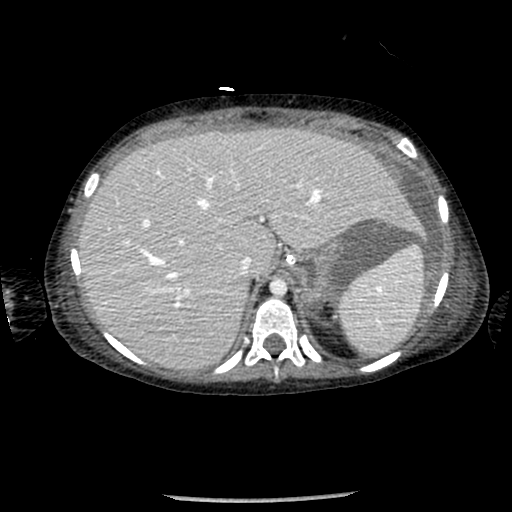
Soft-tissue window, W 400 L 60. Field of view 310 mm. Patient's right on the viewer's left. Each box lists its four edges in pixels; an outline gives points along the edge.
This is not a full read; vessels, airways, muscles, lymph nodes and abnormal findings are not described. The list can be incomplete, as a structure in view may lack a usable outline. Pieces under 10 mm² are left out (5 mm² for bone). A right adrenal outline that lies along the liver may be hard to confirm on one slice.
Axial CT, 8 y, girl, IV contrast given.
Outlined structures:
Liver: outline (272, 128) (316, 132) (368, 149) (387, 170) (416, 216) (424, 236) (378, 219) (365, 218) (327, 241) (310, 247) (297, 247) (267, 227) (275, 236) (273, 258) (263, 273) (249, 279) (239, 326) (223, 355) (199, 369) (173, 368) (141, 357) (102, 323) (82, 280) (80, 235) (96, 192) (125, 156) (150, 144) (197, 134). The vertebral canal is at left=263, top=333, right=286, bottom=353. Esophagus at left=281, top=246, right=301, bottom=267. The stomach is at outline (335, 239) (339, 241) (339, 249) (327, 270) (323, 287) (318, 296) (307, 300) (304, 298) (300, 290) (294, 272) (304, 261) (305, 250) (322, 246). Spleen: outline (411, 244) (420, 246) (423, 258) (423, 291) (415, 320) (405, 337) (390, 350) (375, 355) (360, 353) (351, 346) (342, 328) (340, 296) (359, 275). The bone is at left=71, top=249, right=80, bottom=274; left=85, top=174, right=98, bottom=196; outline (105, 333) (109, 334) (116, 339) (135, 356) (139, 358) (143, 363) (134, 361) (118, 351) (108, 341) (104, 335); left=215, top=351, right=241, bottom=373; outline (272, 299) (277, 299) (284, 303) (292, 314) (297, 338) (295, 342) (304, 360) (303, 364) (300, 366) (296, 365) (288, 357) (282, 359) (278, 358) (286, 348) (286, 343) (284, 338) (277, 332) (272, 332) (267, 335) (262, 343) (262, 347) (270, 355) (270, 359) (261, 357) (251, 365) (247, 365) (245, 362) (254, 340) (252, 330) (257, 311) (262, 304); left=300, top=335, right=320, bottom=362; outline (394, 352) (399, 352) (399, 355) (387, 365) (373, 371) (363, 371) (361, 369); left=397, top=138, right=416, bottom=157; left=434, top=273, right=447, bottom=306; left=438, top=196, right=448, bottom=222. Body surface (skin): outline (255, 92) (316, 94) (360, 100) (387, 110) (407, 124) (432, 153) (463, 206) (481, 250) (491, 290) (503, 303) (498, 326) (492, 331) (476, 334) (445, 357) (378, 381) (281, 395) (204, 395) (171, 391) (89, 361) (51, 325) (43, 325) (25, 336) (17, 335) (1, 299) (1, 268) (16, 266) (36, 272) (42, 267) (68, 194) (104, 143) (127, 122) (159, 106) (223, 93).